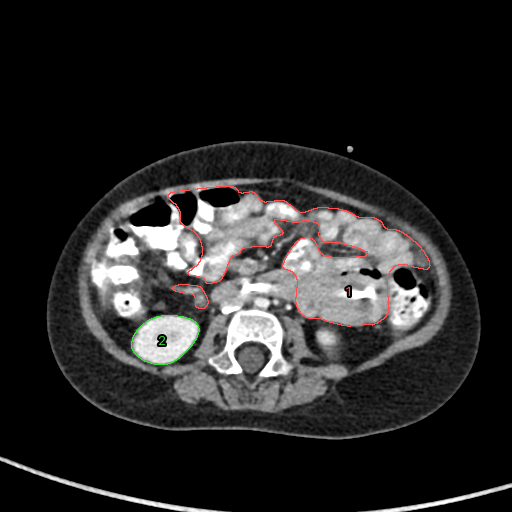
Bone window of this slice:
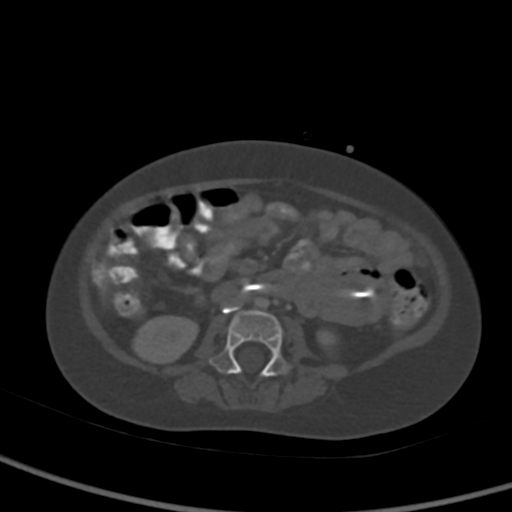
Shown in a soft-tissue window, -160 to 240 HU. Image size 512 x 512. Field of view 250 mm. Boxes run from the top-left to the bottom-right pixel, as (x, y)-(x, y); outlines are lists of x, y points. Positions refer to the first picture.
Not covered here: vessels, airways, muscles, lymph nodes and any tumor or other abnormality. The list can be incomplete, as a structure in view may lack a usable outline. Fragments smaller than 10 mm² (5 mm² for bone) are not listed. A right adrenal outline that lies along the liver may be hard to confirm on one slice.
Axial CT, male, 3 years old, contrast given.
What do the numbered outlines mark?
1: small intestine
2: right kidney
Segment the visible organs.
| Label | Position |
|---|---|
| Large intestine | outline (162, 194) (177, 210) (180, 225) (196, 237) (200, 256) (191, 267) (174, 276) (171, 286) (154, 302) (146, 319) (134, 327) (100, 304) (90, 282) (90, 267) (111, 226) (150, 198); (389, 266)-(431, 338); 26.7 cm² |
| Right kidney | outline (161, 315) (177, 315) (190, 318) (196, 322) (199, 331) (192, 345) (179, 358) (167, 364) (154, 364) (138, 357) (131, 348) (131, 341) (134, 333) (143, 323); 6.2 cm² |
| Small intestine | outline (216, 186) (233, 186) (242, 193) (252, 191) (265, 202) (284, 200) (300, 212) (328, 207) (346, 210) (359, 217) (374, 217) (386, 228) (399, 230) (415, 241) (430, 265) (423, 269) (399, 264) (389, 272) (388, 312) (377, 323) (347, 326) (308, 318) (296, 306) (296, 277) (282, 267) (294, 243) (300, 238) (310, 237) (321, 253) (332, 257) (364, 256) (367, 252) (339, 242) (322, 241) (315, 222) (275, 219) (283, 233) (275, 236) (270, 246) (243, 248) (230, 258) (219, 281) (206, 283) (202, 277) (187, 273) (200, 260) (202, 247) (197, 235) (180, 222) (180, 212) (168, 194); outline (178, 284) (200, 286) (207, 297) (207, 305) (204, 308) (196, 307) (195, 298) (192, 294) (175, 291) (171, 288); 42.8 cm² |
| Duodenum | (211, 270)-(294, 306); 4.7 cm² |
| Left kidney | (316, 326)-(341, 359); 1.6 cm² |
| Bones | outline (249, 310) (263, 311) (277, 320) (282, 331) (279, 352) (281, 359) (288, 366) (284, 372) (268, 376) (260, 375) (271, 359) (272, 352) (266, 344) (253, 339) (243, 341) (233, 350) (233, 357) (241, 368) (239, 373) (220, 371) (209, 363) (208, 359) (210, 356) (218, 354) (225, 348) (228, 328) (234, 316) (240, 311) |
| Skin surface | outline (249, 140) (296, 144) (352, 156) (413, 192) (449, 231) (475, 284) (480, 333) (477, 352) (467, 376) (454, 394) (434, 412) (398, 429) (348, 439) (319, 439) (239, 429) (159, 429) (126, 421) (101, 410) (84, 398) (64, 376) (50, 346) (46, 307) (54, 267) (79, 220) (113, 186) (152, 162) (205, 145) |